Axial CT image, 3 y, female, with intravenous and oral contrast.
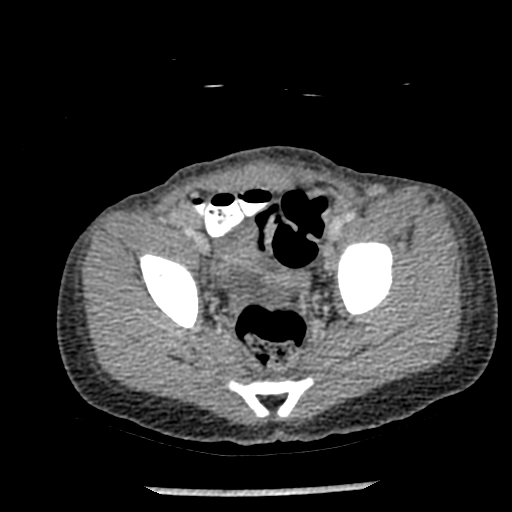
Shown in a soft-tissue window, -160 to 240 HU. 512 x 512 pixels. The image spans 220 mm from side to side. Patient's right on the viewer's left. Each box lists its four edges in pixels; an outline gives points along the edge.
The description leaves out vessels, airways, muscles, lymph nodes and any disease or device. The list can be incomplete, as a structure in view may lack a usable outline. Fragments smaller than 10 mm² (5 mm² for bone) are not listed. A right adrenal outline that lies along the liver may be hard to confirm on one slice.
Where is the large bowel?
Outline (295, 186) (317, 188) (332, 195) (319, 260) (315, 265) (299, 271) (281, 267) (258, 252) (253, 241) (252, 222) (256, 213) (284, 190).
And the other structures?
Small bowel: outline (256, 186) (274, 188) (275, 196) (231, 229) (214, 238) (208, 234) (186, 197) (190, 190) (196, 188) (234, 191)
Rectum: outline (246, 296) (306, 309) (308, 334) (305, 349) (298, 363) (290, 370) (276, 374) (256, 373) (242, 361) (232, 341) (229, 314) (233, 302)
Bone: outline (146, 254) (175, 262) (184, 267) (191, 276) (196, 287) (198, 300) (196, 319) (191, 327) (179, 325) (154, 301) (144, 280) (140, 265) (140, 259); outline (308, 378) (311, 379) (312, 383) (303, 391) (286, 416) (281, 416) (278, 413) (279, 409) (288, 397) (288, 393) (286, 391) (281, 393) (267, 394) (256, 393) (255, 397) (267, 411) (266, 415) (258, 416) (245, 399) (229, 386) (231, 381) (246, 386) (255, 382) (298, 382); outline (369, 242) (384, 244) (389, 248) (392, 256) (391, 283) (388, 292) (377, 305) (362, 313) (353, 314) (346, 308) (340, 293) (337, 276) (338, 265) (348, 246)
Body surface (skin): outline (263, 146) (304, 148) (353, 169) (432, 183) (453, 192) (467, 204) (487, 245) (497, 296) (497, 330) (493, 348) (483, 370) (471, 384) (409, 417) (380, 427) (310, 442) (257, 446) (202, 443) (169, 437) (105, 413) (82, 397) (64, 367) (56, 327) (60, 281) (77, 238) (111, 205) (160, 183) (187, 166)